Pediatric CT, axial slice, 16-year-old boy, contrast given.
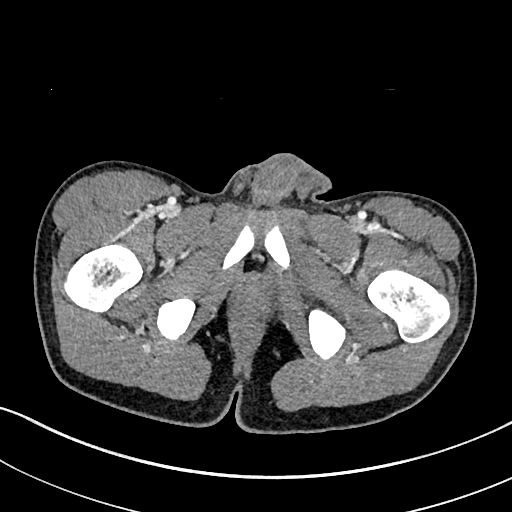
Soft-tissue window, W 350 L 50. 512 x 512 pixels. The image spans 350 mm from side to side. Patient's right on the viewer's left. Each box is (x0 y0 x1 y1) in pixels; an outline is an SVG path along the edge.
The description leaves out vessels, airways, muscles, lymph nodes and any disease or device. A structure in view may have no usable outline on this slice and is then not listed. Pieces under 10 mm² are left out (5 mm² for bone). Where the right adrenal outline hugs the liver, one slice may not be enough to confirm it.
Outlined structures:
- Gonads (testes): (232 168 253 195); (295 169 330 199)
- Right proximal femur: outline M111 244H119L130 250L142 268V275L134 285L116 297L109 308L102 312L91 311L72 301L65 290L64 280L80 257Z
- Left proximal femur: outline M387 270H399L411 274L432 286L446 298L449 305V318L428 339L414 343L405 341L399 334L396 321L380 310L368 297V286L379 274Z
- Other bones: (157 298 195 339); outline M245 227H247L253 235V244L251 248L238 261L228 267H225L224 259Z; (265 227 289 267); (308 310 345 359)
- Outer skin contour: outline M281 153L292 154L328 175L334 186L330 193L337 198L378 190L416 194L445 207L463 227L475 261V310L461 351L434 388L411 407L371 425L325 433L268 436L245 430L229 416L203 427L160 423L105 405L65 385L54 373L44 350L33 280L38 228L46 206L59 186L86 166L119 160L155 168L198 190L214 192L242 168Z